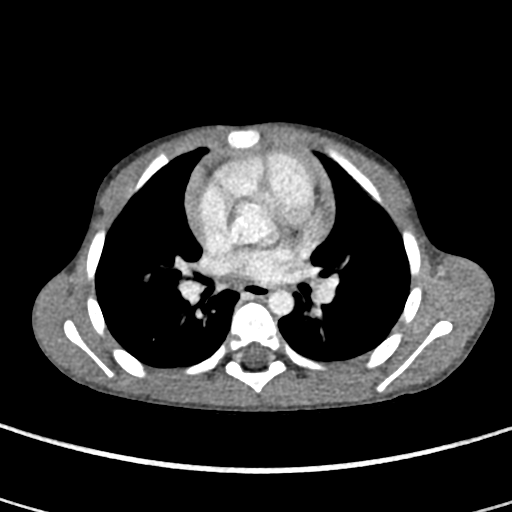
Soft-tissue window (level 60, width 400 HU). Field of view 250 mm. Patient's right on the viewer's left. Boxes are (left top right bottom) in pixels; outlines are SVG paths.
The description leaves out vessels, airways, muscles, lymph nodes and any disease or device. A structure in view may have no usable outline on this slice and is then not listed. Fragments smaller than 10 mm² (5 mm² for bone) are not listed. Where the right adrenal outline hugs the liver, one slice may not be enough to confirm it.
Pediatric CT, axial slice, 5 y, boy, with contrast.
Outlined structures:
The spinal canal is at (241 343 269 368). The right lung is at outline M198 149L203 152L189 172L183 190V216L201 252L192 261L177 253L170 265L159 263L157 266L179 273L177 282L171 287L193 309V317L201 321L204 329L216 309L211 307L205 311L203 304L226 290L234 292L237 299L231 308L229 328L210 355L187 365L161 367L140 360L112 334L98 300L96 271L106 237L133 197L174 159Z with a hole M148 271L152 276L144 284L141 278Z with a hole M186 309L188 316L179 327L178 315Z; (203 288 211 299). Left lung: outline M325 160L335 163L387 215L401 239L409 270L403 308L387 334L374 347L343 359H316L300 353L286 340L278 326L280 319L290 314L299 302L304 307L301 314L306 321L320 322L319 334L325 341L323 307L336 297L340 273L351 258L347 253L328 269L313 261L317 249L334 230L338 216L336 189L324 165Z. Heart at outline M264 148L287 151L310 167L323 201L321 229L303 261L286 275L264 280L214 272L205 263L206 245L199 215L202 192L227 160L243 152Z. The thymus is at outline M275 134H285L299 141L320 164L332 188L334 199L333 219L330 222L326 220L322 187L314 170L302 157L282 147L259 146L234 153L210 175L198 198L197 212L201 233L196 236L187 218L185 197L188 183L197 165L209 153L218 148H247Z. Esophagus at (241 283 271 296). Bones: outline M67 320H70L73 323L82 341L113 374L112 376H108L90 355L77 344L74 343L65 334L64 324Z; outline M100 232H103V245L93 275L92 277H89L86 265L87 256L92 241L95 236Z; (87 298 104 333); outline M118 349L123 350L138 361L144 373L142 376L140 377L131 374L118 363L114 356V351Z; outline M162 154L166 157L167 161L137 188L136 186L144 172L150 164Z; outline M222 346L224 347V352L213 367L197 373L187 372V370L193 366L211 358Z; outline M232 361L235 362L245 373L265 372L268 370L270 364L275 361H280L285 369L272 377L257 392L250 385L234 377L226 371V366Z; (228 130 258 148); (230 302 279 349); outline M286 346L298 356L313 362L321 367L317 369L296 363L286 352Z; outline M331 151L335 152L347 160L369 180L375 188L379 196V200L374 197L331 155Z; outline M394 334L400 335L399 343L394 351L380 364L369 367L368 363L375 349L386 339Z; outline M440 321H448L452 325L451 330L446 334L434 338L428 343L401 373L395 377L381 391H379L377 389L378 386L404 363L424 341L433 327Z; (404 232 420 273); (404 288 421 322). Skin surface: outline M259 122H297L338 132L378 152L401 173L431 239L444 250L475 263L491 284V313L467 356L442 381L420 393H406L371 403L275 411H227L165 405L100 391L64 374L38 344L32 326V312L41 290L80 246L96 194L110 169L143 144L173 132L210 124L248 125Z.